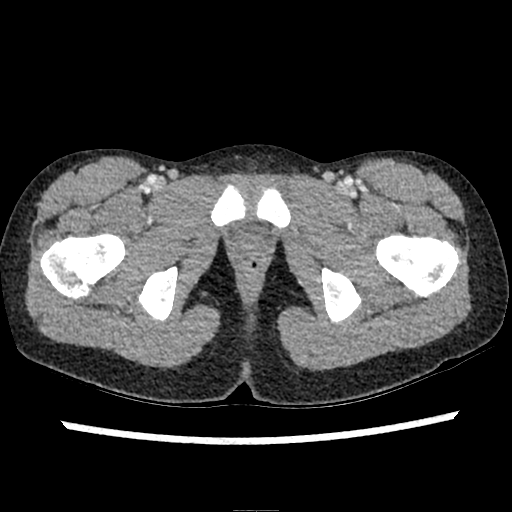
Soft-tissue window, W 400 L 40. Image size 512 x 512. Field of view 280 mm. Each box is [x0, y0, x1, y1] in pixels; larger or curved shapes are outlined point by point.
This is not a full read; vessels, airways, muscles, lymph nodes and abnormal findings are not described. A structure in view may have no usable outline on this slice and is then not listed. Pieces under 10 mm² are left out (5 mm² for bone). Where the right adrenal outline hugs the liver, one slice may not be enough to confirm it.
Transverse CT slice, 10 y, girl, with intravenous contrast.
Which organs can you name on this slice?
Right proximal femur, rectum and left proximal femur.
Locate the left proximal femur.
Outline 394,235 415,239 436,238 448,242 456,253 457,264 446,283 423,297 386,270 378,261 376,246 383,238.
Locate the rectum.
At [240, 255, 265, 275].
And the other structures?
- Right proximal femur: outline 100,234 112,234 122,241 123,259 97,280 89,293 75,298 63,294 44,273 40,265 41,256 54,243 64,238 88,238
- Other bones: [139, 267, 177, 320]; [211, 185, 245, 226]; [257, 189, 290, 227]; [321, 268, 360, 322]
- Outer skin contour: outline 243,144 277,146 320,161 339,160 367,152 407,150 434,156 454,167 483,201 510,273 510,298 496,333 475,351 407,386 352,403 310,408 271,405 244,391 207,403 147,403 67,379 33,364 23,355 1,298 1,230 21,194 40,171 63,156 84,150 122,149 181,160